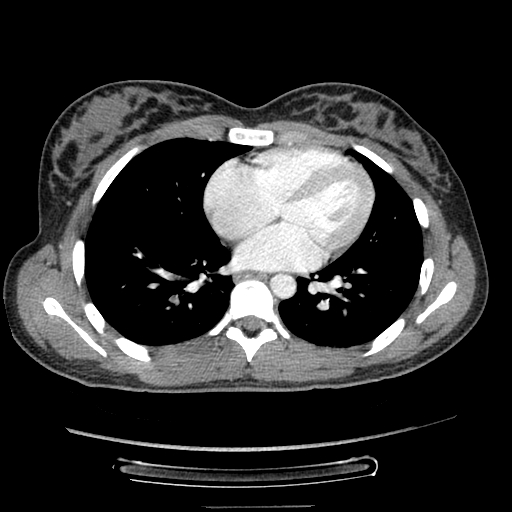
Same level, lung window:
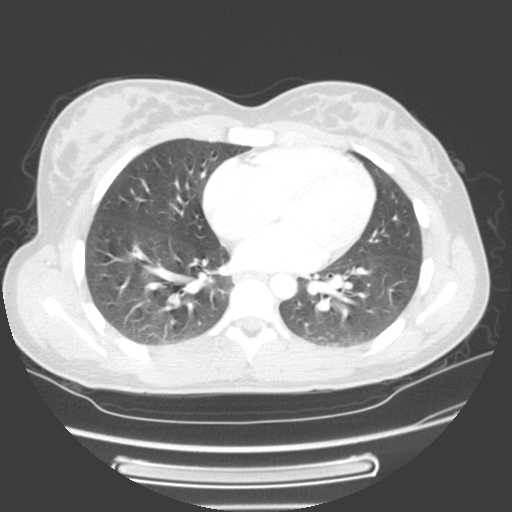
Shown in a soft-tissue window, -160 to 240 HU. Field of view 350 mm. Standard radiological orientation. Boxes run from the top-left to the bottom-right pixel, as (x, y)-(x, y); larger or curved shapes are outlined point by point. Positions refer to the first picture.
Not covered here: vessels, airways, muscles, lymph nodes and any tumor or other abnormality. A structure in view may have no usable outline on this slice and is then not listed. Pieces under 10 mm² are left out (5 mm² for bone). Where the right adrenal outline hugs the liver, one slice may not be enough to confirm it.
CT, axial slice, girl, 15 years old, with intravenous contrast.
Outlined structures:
The spinal canal is at (242, 315)-(260, 329). The right lung is at outline (178, 138) (226, 142) (247, 148) (223, 160) (207, 178) (201, 194) (203, 215) (229, 258) (216, 269) (204, 267) (195, 277) (175, 273) (159, 262) (143, 267) (150, 274) (183, 285) (181, 292) (172, 293) (167, 298) (161, 312) (177, 308) (184, 296) (213, 284) (215, 275) (228, 278) (231, 286) (226, 291) (218, 289) (227, 295) (227, 306) (202, 333) (171, 340) (164, 334) (157, 343) (142, 343) (119, 331) (96, 306) (86, 279) (86, 238) (100, 201) (126, 166) (145, 150) with a hole (134, 244) (145, 253) (149, 262) (129, 255) with a hole (149, 281) (159, 281) (164, 287) (146, 291) (145, 285) with a hole (186, 299) (194, 304) (191, 312) (183, 303). The left lung is at outline (360, 156) (393, 179) (411, 201) (421, 233) (419, 276) (407, 304) (375, 336) (346, 345) (339, 341) (316, 342) (297, 335) (284, 322) (279, 308) (282, 302) (296, 294) (301, 278) (306, 280) (308, 294) (318, 296) (317, 312) (327, 312) (333, 306) (341, 313) (342, 320) (348, 315) (346, 305) (354, 302) (345, 293) (352, 289) (348, 276) (332, 273) (322, 279) (320, 273) (360, 238) (372, 214) (376, 186) with a hole (353, 267) (363, 267) (370, 272) (356, 276) (347, 271). Heart: outline (280, 146) (315, 146) (340, 152) (364, 170) (373, 189) (369, 213) (356, 238) (337, 256) (311, 271) (276, 272) (248, 264) (213, 228) (204, 208) (208, 182) (222, 165) (243, 154). Esophagus: (232, 270)-(247, 281). Right breast at outline (124, 85) (204, 96) (210, 105) (179, 121) (133, 134) (67, 196) (55, 198) (50, 192) (48, 175) (58, 130) (80, 103) (99, 92). The left breast is at outline (312, 91) (355, 91) (365, 99) (389, 106) (404, 124) (414, 127) (432, 142) (439, 164) (449, 174) (450, 190) (439, 193) (432, 189) (391, 147) (377, 140) (354, 131) (330, 130) (306, 121) (285, 118) (278, 113) (286, 101). Bones: outline (48, 297) (52, 297) (57, 301) (68, 317) (104, 350) (106, 353) (104, 356) (88, 344) (67, 321) (59, 316) (49, 314) (44, 309) (43, 302); (72, 241)-(83, 284); outline (87, 304) (92, 304) (101, 315) (104, 321) (101, 333) (92, 325) (86, 315) (84, 308); outline (134, 148) (137, 148) (135, 153) (113, 178) (102, 195) (94, 202) (93, 199) (95, 191) (98, 184) (107, 171) (118, 160); outline (119, 338) (124, 338) (143, 347) (146, 350) (149, 360) (144, 362) (129, 356) (116, 343) (116, 340); outline (250, 280) (263, 283) (269, 290) (273, 313) (279, 324) (288, 334) (288, 337) (284, 337) (272, 321) (267, 321) (252, 314) (235, 319) (231, 318) (219, 332) (214, 335) (210, 333) (229, 313) (231, 307) (231, 295) (235, 287) (241, 282); outline (231, 327) (238, 328) (246, 338) (256, 338) (264, 329) (268, 328) (275, 332) (276, 338) (263, 343) (252, 356) (251, 360) (248, 361) (243, 348) (235, 340) (229, 338) (226, 335) (226, 332); (230, 128)-(272, 145); outline (355, 146) (362, 146) (373, 152) (388, 164) (392, 170) (385, 170) (366, 155) (358, 151) (355, 148); outline (400, 319) (403, 320) (404, 324) (398, 335) (385, 347) (374, 353) (365, 355) (372, 348) (375, 339) (392, 324); (414, 198)-(428, 226); outline (449, 282) (454, 282) (456, 285) (452, 297) (448, 301) (430, 312) (422, 321) (417, 322) (416, 320) (418, 316) (423, 313) (435, 301) (441, 291); (420, 259)-(433, 293). Skin surface at outline (124, 80) (179, 82) (247, 107) (259, 106) (290, 90) (322, 82) (365, 86) (393, 100) (437, 141) (465, 190) (488, 279) (485, 306) (476, 323) (451, 348) (413, 371) (333, 389) (152, 393) (91, 387) (45, 368) (14, 337) (2, 298) (1, 283) (12, 258) (38, 229) (40, 159) (53, 124) (68, 106) (87, 92).